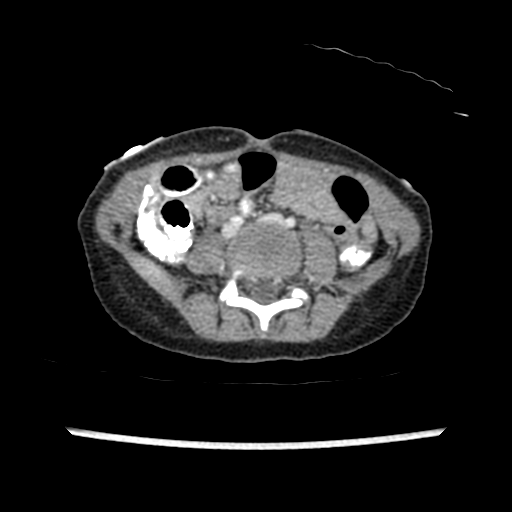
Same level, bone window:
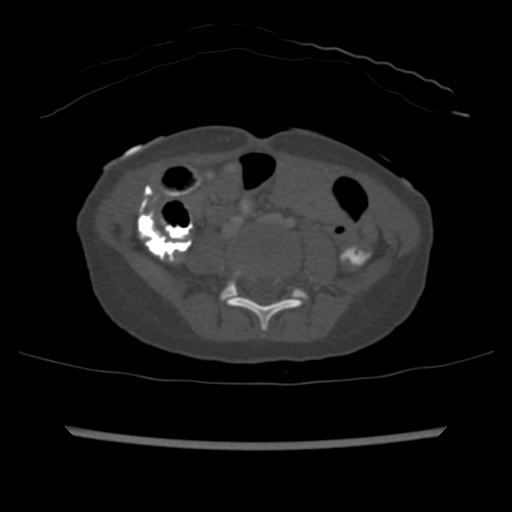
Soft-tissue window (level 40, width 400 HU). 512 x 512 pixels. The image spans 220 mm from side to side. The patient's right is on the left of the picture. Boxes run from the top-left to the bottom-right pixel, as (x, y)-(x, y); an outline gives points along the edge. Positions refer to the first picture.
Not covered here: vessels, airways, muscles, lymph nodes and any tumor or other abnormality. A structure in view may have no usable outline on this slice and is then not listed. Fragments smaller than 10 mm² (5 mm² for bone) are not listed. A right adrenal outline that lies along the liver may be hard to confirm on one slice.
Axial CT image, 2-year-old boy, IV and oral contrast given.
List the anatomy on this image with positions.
| Label | Position |
|---|---|
| Small intestine | outline (249, 148) (268, 150) (284, 162) (335, 174) (329, 181) (327, 192) (336, 209) (354, 228) (371, 214) (375, 220) (377, 241) (349, 241) (338, 245) (317, 221) (270, 203) (268, 197) (274, 190) (274, 184) (253, 196) (254, 206) (248, 215) (235, 212) (220, 225) (184, 238) (167, 236) (157, 220) (161, 203) (155, 181) (157, 172) (173, 161) (186, 161) (199, 168) (214, 168) |
| Large intestine | outline (147, 183) (150, 183) (154, 187) (158, 195) (158, 204) (154, 217) (156, 225) (161, 233) (170, 240) (180, 241) (189, 238) (191, 239) (190, 246) (178, 260) (163, 260) (156, 257) (147, 250) (138, 236) (137, 215) (142, 192); (329, 173)-(371, 226); (338, 243)-(374, 272) |
| Bones | outline (231, 280) (234, 281) (237, 294) (239, 296) (248, 298) (260, 305) (269, 305) (283, 299) (291, 298) (292, 292) (296, 288) (303, 291) (307, 297) (304, 299) (301, 297) (300, 299) (302, 303) (297, 307) (282, 309) (276, 312) (269, 319) (267, 323) (267, 328) (263, 330) (260, 326) (260, 319) (251, 310) (244, 307) (228, 305) (225, 300) (222, 300) (220, 298) (222, 291) |
| Skin surface | outline (212, 126) (234, 128) (258, 137) (291, 130) (320, 134) (370, 158) (419, 193) (431, 219) (429, 258) (419, 297) (398, 325) (376, 341) (340, 355) (309, 360) (232, 363) (191, 357) (149, 344) (129, 333) (107, 313) (94, 290) (79, 234) (80, 214) (90, 192) (107, 166) (128, 150) (171, 134) |